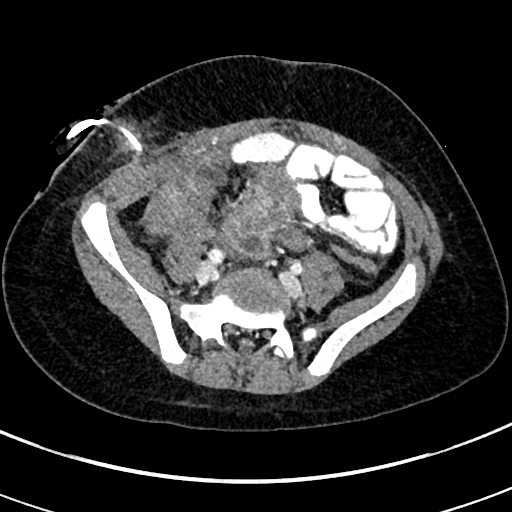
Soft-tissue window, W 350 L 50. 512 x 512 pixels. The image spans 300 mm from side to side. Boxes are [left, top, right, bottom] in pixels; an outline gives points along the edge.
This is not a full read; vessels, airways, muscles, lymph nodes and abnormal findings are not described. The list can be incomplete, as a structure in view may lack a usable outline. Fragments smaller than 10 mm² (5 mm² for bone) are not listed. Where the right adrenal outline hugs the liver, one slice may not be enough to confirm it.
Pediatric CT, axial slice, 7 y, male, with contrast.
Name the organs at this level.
Small intestine and large intestine.
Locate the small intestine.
Outline 270,129 285,130 302,142 353,158 382,180 395,200 401,225 397,246 388,259 374,259 335,235 315,227 307,230 315,240 314,247 298,252 274,242 273,253 268,259 249,262 233,259 191,233 177,233 159,243 143,232 140,218 144,208 156,188 173,171 209,150 with a hole 235,165 246,183 244,190 235,200 223,202 214,210 213,204 with a hole 320,177 327,177 346,190 346,216 326,214 322,210 319,189 313,183.
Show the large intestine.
Outline 332,243 338,244 352,252 372,260 378,266 380,272 376,275 369,275 358,266 343,261 332,251 330,246.
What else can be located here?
Bones: outline 97,202 105,206 109,232 115,250 126,271 144,289 166,305 175,339 185,354 180,363 168,362 162,357 154,325 137,292 98,251 88,236 82,224 82,217 89,207; outline 220,295 227,296 236,307 243,311 256,315 280,311 284,316 282,325 292,344 292,355 288,357 285,353 281,356 275,353 278,346 270,344 272,336 277,331 274,327 248,328 224,322 220,326 223,344 212,337 203,340 180,315 181,308 185,304 210,304; [304, 329, 315, 339]; outline 411,264 415,270 414,294 355,333 339,351 325,373 321,375 312,374 308,368 328,338 340,326 381,302 394,287 405,269
Skin surface: outline 243,54 327,62 363,72 393,91 436,138 477,209 510,297 510,331 496,359 480,375 439,397 363,423 315,431 237,435 134,421 91,407 56,384 22,348 1,305 1,251 18,218 57,164 90,133 104,111 114,106 121,96 185,66